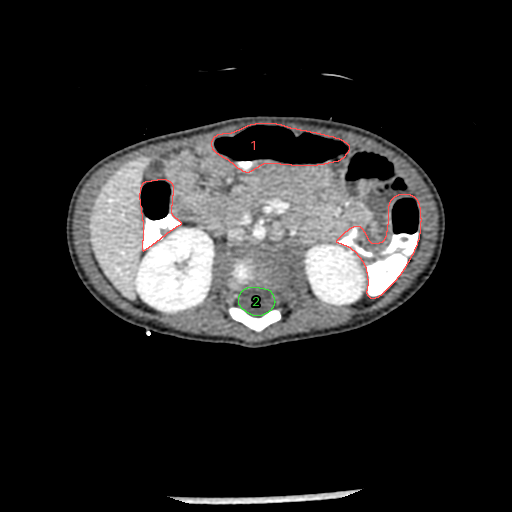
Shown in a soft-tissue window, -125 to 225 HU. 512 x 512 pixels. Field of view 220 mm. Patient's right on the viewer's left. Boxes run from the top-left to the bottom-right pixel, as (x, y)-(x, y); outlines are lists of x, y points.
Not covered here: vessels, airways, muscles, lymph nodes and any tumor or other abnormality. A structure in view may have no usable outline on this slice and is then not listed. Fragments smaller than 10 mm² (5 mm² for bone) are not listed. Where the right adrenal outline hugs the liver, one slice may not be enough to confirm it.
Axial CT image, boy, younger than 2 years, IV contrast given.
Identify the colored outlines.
1: large intestine
2: spinal canal
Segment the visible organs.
[{"structure": "spinal canal", "location": ["(238, 287)-(275, 315)"]},
{"structure": "liver", "location": ["outline (140, 157) (149, 159) (141, 171) (139, 181) (140, 252) (132, 281) (135, 298) (130, 300) (111, 283) (98, 264) (88, 224) (94, 200) (107, 179) (121, 165)"]},
{"structure": "gallbladder", "location": ["(144, 156)-(167, 178)"]},
{"structure": "small intestine", "location": ["outline (205, 140) (209, 140) (209, 147) (215, 155) (244, 174) (266, 164) (293, 167) (337, 164) (354, 147) (369, 148) (392, 159) (413, 192) (395, 193) (388, 199) (385, 231) (379, 241) (372, 240) (364, 227) (355, 223) (331, 242) (317, 241) (306, 246) (287, 232) (282, 214) (292, 203) (281, 197) (272, 197) (253, 206) (224, 235) (215, 236) (173, 213) (175, 185) (164, 175) (171, 154)"]},
{"structure": "large intestine", "location": ["(139, 179)-(181, 251)", "outline (255, 123) (276, 123) (333, 136) (346, 142) (349, 150) (340, 160) (324, 164) (264, 163) (245, 172) (212, 149) (211, 141) (217, 134) (230, 133)", "outline (398, 194) (410, 194) (419, 203) (421, 218) (419, 239) (413, 254) (397, 279) (381, 295) (370, 298) (366, 293) (368, 280) (363, 262) (353, 250) (336, 240) (349, 228) (360, 226) (372, 243) (381, 242) (386, 235) (389, 202)"]},
{"structure": "right kidney", "location": ["outline (180, 227) (197, 228) (212, 239) (214, 253) (211, 283) (201, 303) (178, 313) (167, 314) (154, 309) (139, 297) (135, 279) (138, 267) (148, 251)"]},
{"structure": "left kidney", "location": ["outline (320, 243) (342, 246) (357, 258) (365, 275) (365, 289) (356, 302) (337, 305) (322, 301) (314, 295) (306, 275) (305, 253) (313, 245)"]},
{"structure": "bones", "location": ["outline (231, 308) (239, 308) (253, 318) (261, 318) (272, 310) (277, 310) (280, 314) (280, 318) (277, 321) (270, 323) (258, 331) (234, 319) (229, 311)"]},
{"structure": "skin surface", "location": ["outline (245, 115) (312, 116) (325, 122) (360, 128) (388, 142) (421, 168) (441, 203) (443, 241) (433, 270) (406, 301) (386, 315) (349, 331) (263, 347) (246, 347) (148, 331) (115, 315) (88, 290) (74, 266) (66, 235) (70, 202) (84, 175) (103, 158) (137, 142)"]}]